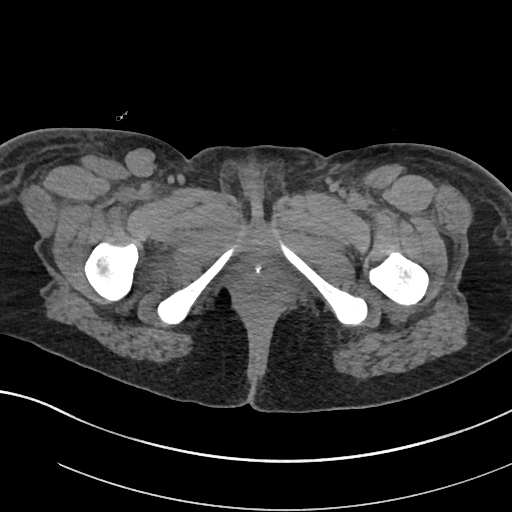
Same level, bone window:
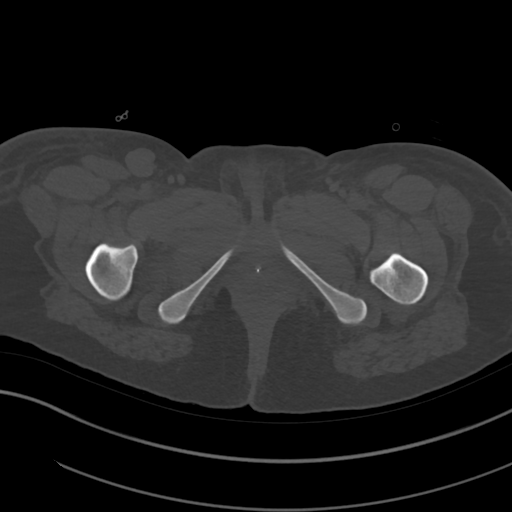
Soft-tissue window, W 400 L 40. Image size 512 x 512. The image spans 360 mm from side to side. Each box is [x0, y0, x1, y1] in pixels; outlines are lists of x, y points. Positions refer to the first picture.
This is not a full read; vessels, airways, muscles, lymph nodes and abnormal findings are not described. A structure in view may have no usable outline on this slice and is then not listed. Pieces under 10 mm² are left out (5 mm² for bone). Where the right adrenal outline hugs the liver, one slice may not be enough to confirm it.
Pediatric CT, axial slice, 15-year-old female.
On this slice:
- Right proximal femur: outline 102,242 116,247 134,244 138,250 138,260 133,272 131,288 118,301 109,301 97,294 84,272 86,259 96,245
- Left proximal femur: outline 393,251 400,252 406,258 420,265 428,274 429,284 427,289 420,301 414,305 408,306 396,303 374,286 369,279 370,271
- Other bones: outline 229,250 232,251 230,255 220,269 198,294 187,310 185,316 176,323 168,323 164,321 158,313 158,307 160,303 193,283; outline 282,246 286,247 295,254 310,269 331,286 355,298 362,299 367,308 365,317 358,323 342,322 318,288 288,259 282,249
- Skin surface: outline 43,128 128,130 152,136 188,155 215,146 255,147 262,144 297,146 326,155 390,142 426,144 456,152 482,166 511,190 511,352 466,377 403,401 364,409 271,413 253,407 210,407 169,399 77,365 27,341 1,335 0,145 26,132